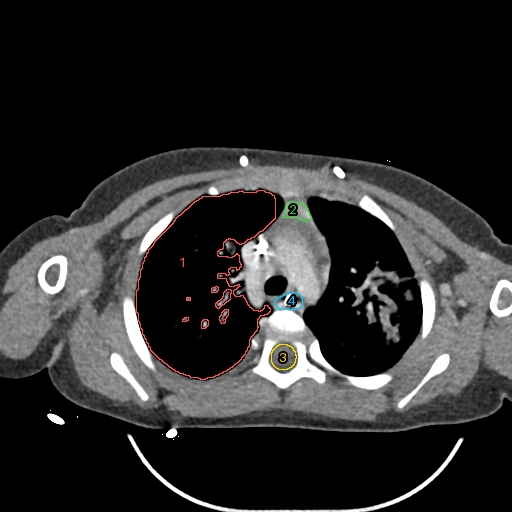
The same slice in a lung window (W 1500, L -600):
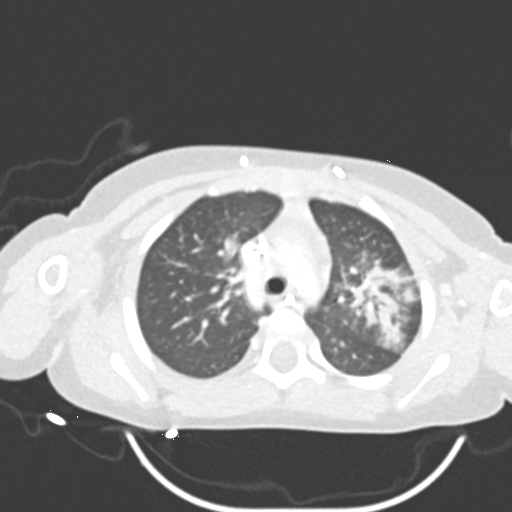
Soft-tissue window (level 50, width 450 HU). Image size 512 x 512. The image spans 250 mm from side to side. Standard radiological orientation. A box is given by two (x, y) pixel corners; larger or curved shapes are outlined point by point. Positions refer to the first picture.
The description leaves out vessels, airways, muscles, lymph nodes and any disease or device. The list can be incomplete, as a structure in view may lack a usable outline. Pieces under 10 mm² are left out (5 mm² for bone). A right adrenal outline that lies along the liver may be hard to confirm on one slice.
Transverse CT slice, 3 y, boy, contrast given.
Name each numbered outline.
1: right lung
2: thymus
3: spinal canal
4: esophagus
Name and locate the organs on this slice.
- Spinal canal: (271, 344)-(296, 369)
- Right lung: outline (242, 190) (264, 190) (274, 195) (275, 218) (244, 243) (239, 244) (229, 238) (223, 243) (217, 254) (231, 257) (237, 253) (241, 266) (237, 270) (231, 267) (228, 270) (230, 274) (219, 273) (217, 277) (226, 278) (230, 286) (239, 284) (233, 293) (243, 295) (254, 310) (259, 311) (267, 305) (270, 311) (257, 320) (257, 330) (237, 363) (213, 377) (190, 377) (159, 359) (142, 334) (136, 312) (140, 269) (154, 241) (194, 201) (202, 196) (219, 196) with a hole (227, 289) (231, 291) (230, 298) (218, 308) (215, 304); about 41.0 cm² on this slice
- Left lung: outline (315, 197) (349, 204) (370, 214) (393, 233) (403, 250) (411, 275) (402, 276) (395, 269) (385, 270) (375, 265) (360, 285) (350, 288) (354, 297) (352, 305) (364, 302) (367, 321) (379, 323) (388, 342) (396, 343) (401, 337) (398, 325) (390, 318) (398, 306) (380, 287) (384, 284) (397, 287) (412, 280) (419, 289) (419, 329) (400, 358) (378, 373) (349, 375) (334, 367) (322, 354) (320, 342) (304, 320) (306, 310) (317, 304) (328, 286) (332, 265) (326, 238) (310, 211) (309, 200); about 29.2 cm² on this slice
- Thymus: (282, 201)-(311, 221)
- Esophagus: (274, 292)-(302, 309); about 1.0 cm² on this slice
- Skeleton: (38, 256)-(67, 293); outline (114, 354) (120, 356) (133, 378) (146, 394) (145, 398) (142, 398) (134, 387) (114, 369) (110, 362) (110, 358); outline (127, 299) (130, 300) (133, 304) (139, 331) (149, 353) (151, 366) (147, 365) (140, 358) (128, 336) (124, 322) (124, 302); outline (168, 215) (170, 216) (170, 220) (166, 226) (145, 249) (141, 249) (142, 241) (149, 230) (161, 219); (210, 188)-(216, 193); (252, 340)-(257, 347); outline (268, 340) (273, 341) (273, 345) (267, 360) (268, 363) (277, 372) (283, 374) (291, 371) (298, 362) (298, 351) (296, 347) (297, 343) (301, 343) (307, 349) (313, 342) (316, 342) (321, 356) (328, 366) (316, 361) (309, 353) (306, 354) (306, 358) (312, 365) (324, 374) (323, 381) (319, 382) (311, 377) (304, 376) (285, 387) (280, 387) (257, 373) (255, 368) (262, 356) (264, 344); (269, 308)-(303, 332); (350, 374)-(389, 389); outline (364, 197) (369, 198) (386, 215) (391, 223) (391, 227) (382, 219) (368, 211) (361, 205) (360, 202); outline (443, 354) (447, 355) (449, 358) (447, 366) (439, 373) (430, 377) (410, 397) (408, 401) (401, 406) (399, 403) (410, 394) (416, 388) (416, 386) (425, 378) (436, 359); (422, 282)-(435, 335); (490, 280)-(511, 316)
- Outer skin contour: outline (196, 146) (265, 148) (386, 164) (424, 178) (476, 212) (511, 245) (510, 403) (465, 423) (429, 425) (403, 431) (324, 431) (280, 426) (172, 426) (160, 431) (135, 427) (73, 403) (55, 387) (44, 369) (26, 377) (1, 377) (1, 246) (35, 222) (72, 210) (115, 172) (161, 152)